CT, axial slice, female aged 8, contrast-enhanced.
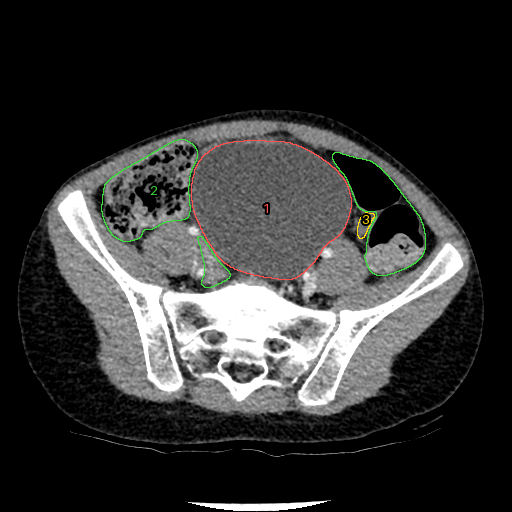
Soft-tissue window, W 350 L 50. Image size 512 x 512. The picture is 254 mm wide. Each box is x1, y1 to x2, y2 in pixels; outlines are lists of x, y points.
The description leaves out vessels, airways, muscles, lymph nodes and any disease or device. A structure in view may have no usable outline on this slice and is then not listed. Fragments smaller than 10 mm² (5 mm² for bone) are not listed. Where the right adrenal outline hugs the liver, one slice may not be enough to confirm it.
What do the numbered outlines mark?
1: bladder
2: large bowel
3: small bowel
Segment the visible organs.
- Small bowel: x1=357 y1=212 x2=374 y2=238
- Large bowel: outline [178, 139, 189, 141, 197, 150, 189, 177, 188, 217, 145, 229, 134, 240, 116, 238, 108, 230, 102, 216, 104, 184, 124, 168]; outline [198, 236, 203, 237, 216, 258, 230, 273, 229, 278, 211, 287, 204, 287, 201, 284, 201, 280, 204, 274, 204, 263, 197, 239]; outline [334, 152, 375, 163, 419, 215, 425, 233, 425, 249, 415, 263, 387, 275, 376, 275, 369, 270, 364, 255, 368, 232, 376, 213, 357, 206, 346, 178, 332, 159]
- Bladder: outline [244, 140, 284, 141, 301, 146, 334, 167, 348, 186, 351, 208, 345, 227, 295, 278, 263, 277, 230, 267, 216, 255, 195, 217, 191, 183, 198, 161, 215, 146]
- Bone: outline [77, 190, 81, 192, 101, 242, 116, 263, 135, 280, 162, 289, 158, 301, 182, 380, 177, 389, 163, 390, 148, 377, 139, 330, 124, 291, 78, 241, 60, 214, 60, 203]; outline [236, 284, 263, 286, 297, 306, 335, 314, 333, 328, 316, 356, 306, 362, 306, 369, 301, 362, 290, 363, 291, 345, 285, 339, 266, 337, 262, 342, 264, 352, 258, 357, 239, 348, 225, 351, 221, 345, 228, 337, 214, 328, 197, 334, 210, 347, 200, 345, 194, 352, 189, 349, 180, 352, 185, 344, 176, 337, 164, 306, 164, 294, 203, 294]; outline [222, 357, 229, 358, 229, 360, 224, 361, 220, 365, 221, 370, 226, 373, 233, 381, 239, 384, 249, 383, 253, 379, 259, 377, 264, 373, 263, 366, 255, 362, 262, 359, 264, 360, 267, 366, 267, 372, 262, 378, 266, 380, 272, 380, 280, 384, 261, 385, 250, 392, 243, 399, 237, 400, 232, 395, 230, 390, 221, 381, 216, 378, 205, 377, 203, 375, 208, 373, 216, 373, 221, 376, 223, 374, 218, 368, 218, 363]; outline [448, 243, 459, 254, 461, 267, 439, 285, 384, 316, 365, 334, 349, 359, 332, 399, 322, 404, 305, 404, 299, 398, 299, 392, 338, 328, 339, 313, 345, 309, 359, 311, 373, 308, 398, 296, 420, 277]
- Body surface (skin): outline [250, 109, 311, 112, 349, 126, 409, 170, 450, 211, 473, 252, 483, 294, 481, 340, 470, 371, 456, 392, 432, 413, 369, 437, 342, 443, 159, 445, 120, 439, 79, 424, 54, 404, 36, 379, 26, 359, 20, 335, 18, 279, 26, 246, 42, 212, 66, 180, 109, 154, 164, 130, 218, 114]